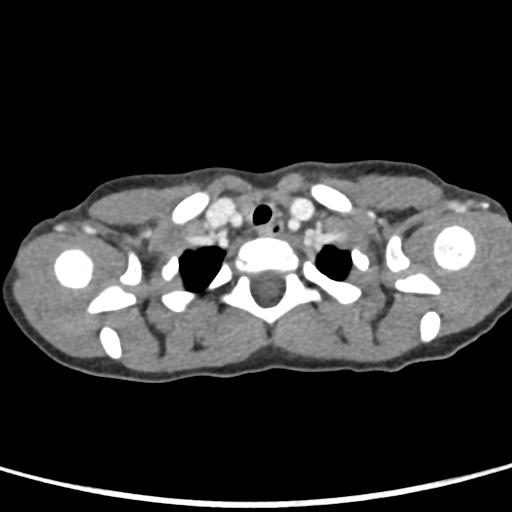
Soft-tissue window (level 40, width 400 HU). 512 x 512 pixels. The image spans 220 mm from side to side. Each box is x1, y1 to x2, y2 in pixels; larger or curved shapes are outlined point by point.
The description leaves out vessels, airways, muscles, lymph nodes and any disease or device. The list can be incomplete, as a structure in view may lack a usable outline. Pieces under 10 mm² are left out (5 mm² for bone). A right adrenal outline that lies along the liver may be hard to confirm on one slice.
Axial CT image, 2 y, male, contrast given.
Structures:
Spinal canal at x1=253 y1=274 x2=281 y2=303. The right lung is at x1=180 y1=247 x2=223 y2=291. The left lung is at x1=316 y1=246 x2=351 y2=279. Esophagus at x1=258 y1=221 x2=283 y2=237. Skeleton: x1=55 y1=250 x2=92 y2=288; x1=88 y1=286 x2=135 y2=313; x1=100 y1=327 x2=121 y2=357; x1=120 y1=254 x2=141 y2=284; x1=162 y1=256 x2=178 y2=280; x1=162 y1=291 x2=193 y2=311; outline [199, 192, 205, 194, 208, 197, 208, 202, 204, 208, 192, 218, 182, 223, 175, 222, 172, 218, 175, 208, 187, 197]; x1=210 y1=265 x2=231 y2=287; outline [289, 274, 294, 274, 305, 289, 315, 291, 319, 295, 319, 298, 299, 303, 271, 322, 224, 300, 224, 297, 233, 291, 240, 278, 245, 277, 248, 280, 249, 292, 255, 303, 261, 308, 274, 307, 280, 302, 286, 292, 286, 277]; x1=236 y1=237 x2=297 y2=271; outline [306, 262, 310, 262, 321, 274, 327, 278, 336, 282, 348, 283, 356, 287, 360, 291, 360, 294, 352, 302, 340, 302, 320, 285, 306, 277, 304, 273, 304, 264]; x1=312 y1=184 x2=351 y2=211; x1=352 y1=249 x2=368 y2=270; x1=386 y1=236 x2=409 y2=271; x1=395 y1=273 x2=439 y2=294; x1=420 y1=312 x2=439 y2=340; x1=434 y1=226 x2=475 y2=269. Outer skin contour at outline [366, 159, 421, 166, 456, 185, 486, 195, 510, 210, 510, 314, 449, 356, 391, 371, 269, 370, 166, 382, 129, 381, 91, 375, 59, 363, 35, 345, 1, 305, 1, 276, 27, 234, 42, 221, 78, 203, 110, 180, 133, 174, 207, 167, 268, 170, 304, 161].